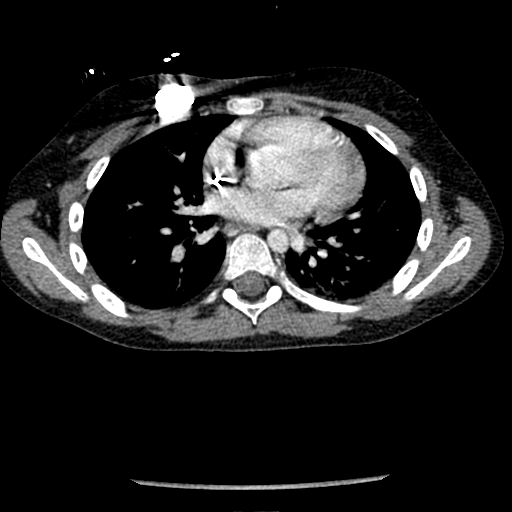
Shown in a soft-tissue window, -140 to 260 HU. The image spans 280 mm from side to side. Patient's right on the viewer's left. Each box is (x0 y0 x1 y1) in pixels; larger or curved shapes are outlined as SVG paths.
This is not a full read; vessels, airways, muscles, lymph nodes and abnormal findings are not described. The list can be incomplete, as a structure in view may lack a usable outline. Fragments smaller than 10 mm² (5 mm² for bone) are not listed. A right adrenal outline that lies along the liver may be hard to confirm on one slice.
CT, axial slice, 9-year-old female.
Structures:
- Spinal canal: outline M250 271L258 273L263 279V287L261 291L255 295H247L243 293L238 285L239 278L244 273Z
- Right lung: outline M217 115L230 116L231 120L213 136L203 152L200 201L190 202L179 185L174 183L171 186L174 198L168 211L188 217V232L172 245L167 258L169 264L178 266L170 298L150 303L138 294L122 292L100 276L82 240L84 213L92 193L112 159L125 148L175 124Z with a hole M165 144L175 153L187 150L182 166L165 149Z with a hole M137 198L146 207L126 212L124 205Z with a hole M163 225H168L174 232L170 236H159L157 229Z; outline M218 237L223 241L224 249L223 257L217 270L201 289L196 292H190L182 286V284L185 282L182 278V275L184 273V260L188 250L193 246H200L204 248L211 240H214Z; (194 216 213 227); 48.8 cm²
- Left lung: (287 257 305 271); outline M338 123L364 132L388 152L405 171L417 201L419 226L411 248L397 270L386 276L378 277L366 271L362 264L369 267L377 260L362 252L353 253L346 249V241L337 232L326 237L316 236L318 230L339 222L358 221L347 228L351 234H360L364 229L360 220L366 205L356 207L364 197L368 166L360 148Z with a hole M385 197L388 199L384 210L373 214L376 205Z; 20.6 cm²
- Heart: outline M270 112L300 113L322 120L343 134L357 150L364 166L363 186L352 206L336 219L306 229L273 227L227 215L209 198L203 181V165L213 140L239 120Z; 45.3 cm²
- Esophagus: (224 222 259 233)
- Bones: outline M27 237L33 239L53 266L66 279L75 284L86 295L87 297L84 300L80 299L73 294L46 265L33 260L26 254L23 249L22 242Z; outline M74 203H78L83 209L81 225L75 231H73L70 228L68 220L70 208Z; outline M71 243L77 245L85 255L86 263L82 273H80L75 268L71 260L69 253V247Z; outline M104 157L108 158V161L103 172L95 184L91 188H88L86 183L90 172L97 162Z; outline M95 284L103 286L123 303L124 311L126 314L124 317L112 313L98 301L92 291V286Z; outline M272 286L279 287L281 293L280 296L276 301L264 308L256 315L255 323L252 321V318L249 315L234 306L223 296L224 290L229 288L236 293L237 298L241 302L253 305L263 302L266 299V295Z; outline M231 97L244 99L256 97L261 101V106L259 109L251 113H233L225 108L227 100Z; outline M244 235H253L266 245L269 256L275 268L273 275L263 274L256 269H247L233 278L226 276V272L230 264L228 249L237 238Z; outline M285 279H287L297 288L313 296L337 304L354 306L358 309L350 312H332L317 309L293 295L286 288L283 282Z; (366 125 397 153); outline M412 260L418 261L416 271L408 284L401 291L395 294L393 292V280L397 273L408 262Z; outline M466 236L470 239V244L465 255L461 259L444 266L418 294L410 299L406 298L405 295L413 287L424 280L445 259L456 243L461 238Z; outline M414 167L419 170L425 183L426 195L425 199L422 201L416 195L410 178V172Z; outline M427 219H430L432 221V234L428 245L423 250L417 242V237L422 223Z
- Skin surface: outline M324 66L368 70L400 85L432 116L477 174L499 217L503 249L495 271L471 297L410 331L375 343L248 352L151 351L117 345L96 337L36 309L1 283V212L15 176L97 93L131 78L162 72L236 78Z